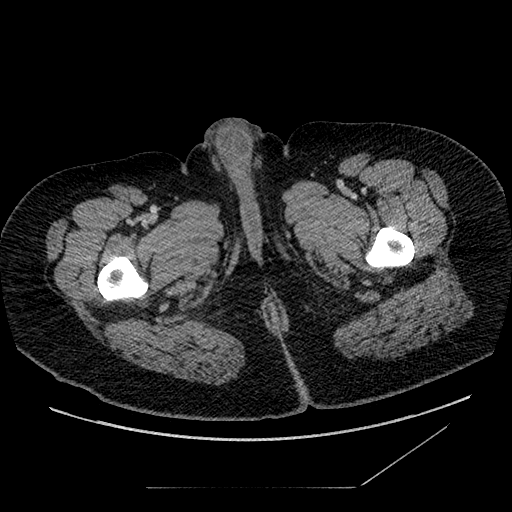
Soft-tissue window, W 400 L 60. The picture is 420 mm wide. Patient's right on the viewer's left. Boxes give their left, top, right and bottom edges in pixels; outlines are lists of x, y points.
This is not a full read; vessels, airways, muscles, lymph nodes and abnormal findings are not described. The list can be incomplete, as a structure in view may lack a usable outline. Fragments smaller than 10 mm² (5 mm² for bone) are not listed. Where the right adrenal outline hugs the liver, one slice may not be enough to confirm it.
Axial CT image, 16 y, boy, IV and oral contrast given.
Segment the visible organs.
- Right proximal femur: outline (121, 256) (129, 260) (137, 275) (147, 284) (147, 288) (139, 297) (127, 296) (116, 300) (108, 300) (98, 290) (98, 277) (100, 272) (108, 264)
- Left proximal femur: outline (383, 228) (389, 228) (398, 231) (412, 241) (414, 246) (413, 255) (410, 261) (405, 265) (375, 267) (368, 262) (367, 256) (372, 250) (378, 233)
- Skin surface: outline (223, 118) (241, 118) (281, 138) (310, 122) (409, 124) (448, 136) (480, 158) (501, 187) (509, 215) (511, 239) (509, 295) (490, 353) (450, 375) (371, 403) (340, 409) (307, 409) (288, 417) (242, 422) (172, 419) (122, 409) (58, 381) (25, 356) (12, 332) (1, 290) (0, 271) (1, 229) (21, 198) (44, 178) (67, 168) (143, 152) (164, 152) (182, 157) (200, 141) (213, 123)